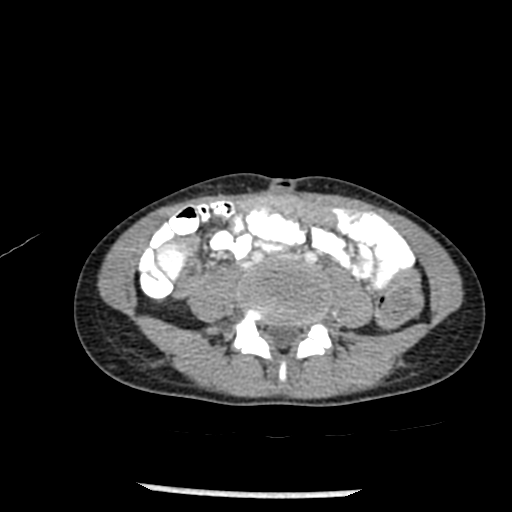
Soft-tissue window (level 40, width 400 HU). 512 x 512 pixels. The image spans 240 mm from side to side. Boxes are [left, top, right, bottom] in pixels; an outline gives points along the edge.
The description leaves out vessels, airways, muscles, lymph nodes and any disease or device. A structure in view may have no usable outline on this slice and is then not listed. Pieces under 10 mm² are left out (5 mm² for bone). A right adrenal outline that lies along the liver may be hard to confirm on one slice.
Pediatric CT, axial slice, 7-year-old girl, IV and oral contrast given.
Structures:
[{"structure": "small intestine", "location": ["outline 253,196 307,196 336,207 376,212 403,237 416,257 396,268 380,288 374,288 364,283 339,258 315,249 292,248 276,253 255,250 241,257 216,250 209,244 209,238 225,226 213,219 201,229 199,247 172,290 163,297 151,296 142,290 138,272 140,262 150,236 170,215 189,204"]},
{"structure": "large intestine", "location": ["[375, 267, 423, 329]"]},
{"structure": "bones", "location": ["outline 249,310 256,311 260,315 259,319 256,319 254,323 259,336 268,345 268,351 270,355 268,358 257,354 243,353 240,348 237,348 234,345 237,335 236,326 244,319", "[280, 363, 285, 379]", "[297, 324, 331, 357]"]},
{"structure": "skin surface", "location": ["outline 237,173 344,180 396,202 436,228 463,254 481,287 484,324 470,357 451,375 427,387 334,406 213,403 144,391 105,373 84,349 74,320 76,285 88,256 106,234 143,207 198,182"]}]